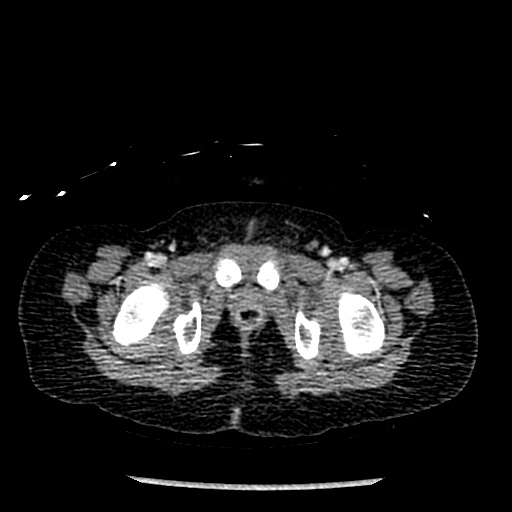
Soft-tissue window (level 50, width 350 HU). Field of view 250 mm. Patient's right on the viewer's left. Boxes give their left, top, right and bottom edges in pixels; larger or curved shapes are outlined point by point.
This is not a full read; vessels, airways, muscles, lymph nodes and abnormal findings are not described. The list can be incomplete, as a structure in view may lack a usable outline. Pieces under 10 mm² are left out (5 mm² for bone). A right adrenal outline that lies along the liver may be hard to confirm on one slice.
Pediatric CT, axial slice, boy, younger than 2 years, IV and oral contrast given.
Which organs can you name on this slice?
Right proximal femur, rectum, prostate and left proximal femur.
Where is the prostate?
At left=234, top=284, right=262, bottom=304.
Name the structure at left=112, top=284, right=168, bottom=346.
Right proximal femur.
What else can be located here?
- Rectum: left=230, top=306, right=265, bottom=331
- Left proximal femur: left=338, top=293, right=384, bottom=354
- Other bones: left=174, top=302, right=201, bottom=353; left=216, top=259, right=241, bottom=286; left=257, top=262, right=278, bottom=289; left=295, top=312, right=320, bottom=359
- Skin surface: outline (241, 193) (262, 193) (293, 200) (327, 214) (352, 233) (377, 229) (403, 230) (424, 236) (444, 249) (463, 275) (476, 316) (477, 353) (464, 387) (449, 400) (405, 417) (308, 437) (252, 438) (234, 434) (189, 435) (147, 427) (93, 407) (60, 401) (36, 384) (20, 334) (18, 302) (28, 266) (48, 239) (62, 230) (86, 224) (149, 226) (190, 204)